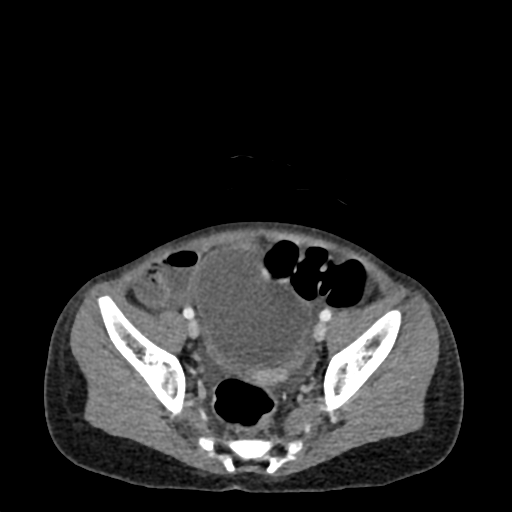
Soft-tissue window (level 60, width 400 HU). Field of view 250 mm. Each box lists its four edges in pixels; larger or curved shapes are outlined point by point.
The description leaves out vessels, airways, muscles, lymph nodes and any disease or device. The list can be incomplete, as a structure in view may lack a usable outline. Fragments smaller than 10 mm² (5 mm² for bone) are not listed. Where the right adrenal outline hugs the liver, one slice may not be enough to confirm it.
CT, axial slice, 5 y, female, contrast given.
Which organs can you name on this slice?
Large intestine, urinary bladder, rectum and uterus and cervix.
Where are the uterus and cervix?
Outline (272, 368) (286, 369) (288, 371) (288, 377) (285, 380) (276, 384) (266, 385) (257, 381) (252, 376) (255, 371).
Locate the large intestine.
Outline (179, 248) (195, 249) (199, 255) (193, 273) (191, 300) (187, 303) (165, 308) (152, 308) (144, 305) (137, 298) (133, 288) (135, 277) (146, 266) (168, 252); outline (282, 239) (291, 239) (302, 246) (319, 245) (336, 255) (361, 260) (367, 268) (367, 284) (360, 302) (350, 307) (331, 307) (318, 300) (308, 301) (286, 283) (268, 278) (262, 265) (262, 257) (272, 244).
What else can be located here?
Urinary bladder: outline (234, 245) (253, 246) (258, 252) (264, 277) (270, 282) (285, 285) (309, 306) (310, 330) (295, 357) (257, 369) (235, 370) (221, 362) (214, 353) (196, 302) (195, 275) (200, 261) (207, 254)
Rectum: outline (227, 376) (256, 382) (267, 388) (275, 398) (275, 411) (270, 421) (261, 430) (253, 434) (236, 432) (226, 427) (214, 414) (211, 406) (214, 387) (222, 378)
Skeleton: outline (103, 296) (108, 296) (144, 337) (173, 355) (179, 362) (185, 387) (182, 406) (177, 413) (175, 414) (162, 403) (140, 373) (114, 345) (99, 306) (98, 301); left=200, top=438, right=213, bottom=450; left=224, top=457, right=234, bottom=471; outline (241, 440) (257, 440) (269, 442) (270, 446) (267, 450) (267, 453) (271, 458) (275, 458) (278, 462) (288, 456) (290, 444) (300, 443) (301, 446) (296, 452) (292, 454) (292, 459) (287, 459) (274, 471) (269, 472) (267, 470) (270, 465) (270, 461) (268, 459) (258, 460) (254, 457) (244, 458) (232, 449) (230, 443); outline (393, 310) (399, 312) (400, 323) (387, 355) (345, 402) (331, 411) (326, 409) (324, 379) (331, 359) (380, 318)
Outer skin contour: outline (245, 220) (300, 224) (338, 235) (413, 278) (431, 294) (453, 333) (464, 388) (459, 432) (452, 448) (440, 462) (419, 474) (375, 487) (322, 493) (256, 494) (133, 485) (89, 471) (58, 449) (45, 418) (44, 374) (52, 332) (71, 297) (95, 276) (158, 246) (200, 228)